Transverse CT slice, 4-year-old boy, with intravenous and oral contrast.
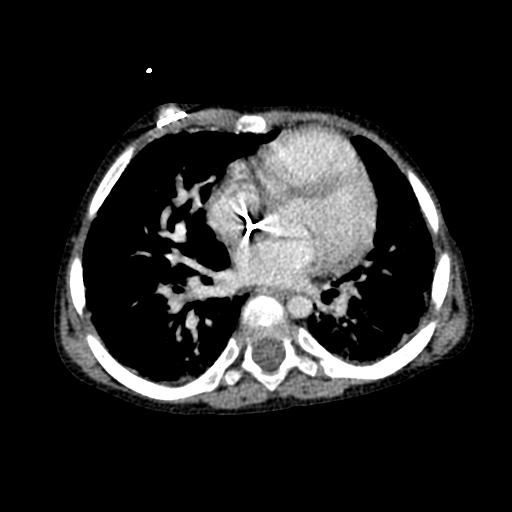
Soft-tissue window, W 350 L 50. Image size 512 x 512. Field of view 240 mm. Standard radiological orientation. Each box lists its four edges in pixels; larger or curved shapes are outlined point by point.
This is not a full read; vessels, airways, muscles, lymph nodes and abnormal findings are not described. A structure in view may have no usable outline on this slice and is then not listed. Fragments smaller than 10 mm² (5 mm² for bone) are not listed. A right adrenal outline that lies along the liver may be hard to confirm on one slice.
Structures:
- Spinal canal: left=251, top=338, right=285, bottom=369
- Right lung: outline (199, 132) (245, 134) (256, 143) (250, 151) (224, 165) (214, 166) (206, 177) (187, 186) (184, 177) (189, 167) (186, 164) (183, 163) (171, 178) (174, 194) (159, 212) (155, 233) (161, 244) (155, 251) (171, 270) (176, 268) (183, 276) (175, 282) (165, 283) (158, 279) (153, 290) (133, 298) (129, 309) (146, 297) (153, 298) (153, 307) (135, 313) (137, 318) (128, 322) (119, 338) (127, 338) (129, 345) (114, 350) (101, 334) (94, 319) (95, 313) (88, 304) (84, 248) (92, 224) (99, 217) (106, 199) (117, 196) (113, 188) (147, 146) (166, 136) (191, 136) with a hole (135, 245) (152, 251) (157, 258) (128, 258); outline (235, 296) (242, 297) (243, 301) (225, 346) (213, 362) (196, 375) (185, 375) (175, 380) (153, 380) (143, 375) (131, 363) (131, 358) (145, 347) (138, 341) (142, 332) (135, 326) (138, 321) (162, 335) (166, 328) (174, 324) (194, 333) (205, 308) (215, 301); left=168, top=205, right=188, bottom=228; outline (200, 211) (203, 214) (203, 222) (213, 233) (213, 237) (215, 240) (214, 244) (222, 245) (227, 253) (229, 262) (221, 269) (213, 269) (208, 265) (202, 263) (200, 260) (205, 255) (204, 254) (198, 253) (190, 255) (181, 249) (181, 247) (184, 247) (188, 252) (192, 251) (191, 245) (195, 244) (196, 241) (189, 235) (190, 229) (188, 226) (188, 221)
- Left lung: left=326, top=333, right=367, bottom=360; outline (358, 137) (378, 147) (406, 180) (417, 204) (417, 218) (425, 226) (433, 251) (431, 279) (421, 293) (423, 307) (417, 321) (410, 330) (392, 337) (392, 344) (384, 353) (377, 349) (374, 340) (374, 333) (387, 334) (374, 321) (368, 307) (373, 289) (369, 281) (394, 275) (387, 261) (393, 259) (388, 256) (398, 248) (398, 241) (392, 240) (385, 247) (378, 247) (374, 242) (380, 200) (366, 163) (354, 144)
- Heart: outline (306, 124) (337, 129) (349, 140) (375, 197) (372, 242) (365, 255) (340, 276) (274, 283) (258, 281) (247, 276) (234, 263) (232, 254) (211, 227) (207, 209) (229, 164) (248, 158) (261, 146) (276, 139) (282, 131)
- Esophagus: left=274, top=288, right=292, bottom=304
- Bones: left=70, top=259, right=84, bottom=313; outline (89, 335) (118, 364) (130, 373) (166, 388) (181, 388) (202, 376) (223, 353) (231, 339) (234, 340) (238, 350) (236, 356) (223, 370) (217, 384) (212, 389) (177, 399) (159, 399) (128, 387) (110, 374) (94, 355) (87, 340); outline (130, 149) (131, 154) (129, 159) (117, 179) (97, 209) (93, 213) (90, 213) (90, 206) (92, 200) (103, 179) (118, 159); left=226, top=372, right=238, bottom=383; left=236, top=116, right=265, bottom=131; outline (285, 339) (289, 341) (289, 344) (293, 350) (294, 355) (299, 359) (301, 363) (311, 362) (316, 366) (315, 373) (312, 375) (301, 369) (298, 365) (293, 365) (285, 370) (283, 377) (272, 389) (270, 389) (251, 371) (246, 369) (242, 365) (245, 360) (245, 353) (249, 346) (251, 349) (251, 359) (259, 367) (260, 373) (266, 376) (273, 376) (279, 372) (280, 366) (286, 357) (286, 350) (284, 345); left=244, top=296, right=282, bottom=326; outline (431, 323) (434, 324) (432, 333) (422, 349) (395, 371) (378, 378) (332, 377) (325, 372) (321, 364) (323, 359) (306, 350) (298, 339) (301, 328) (335, 358) (352, 366) (364, 367) (372, 366) (396, 352); outline (410, 173) (420, 182) (433, 203) (438, 220) (437, 228) (435, 230) (429, 222) (414, 191) (409, 177); left=432, top=255, right=449, bottom=307
- Skin surface: outline (170, 103) (323, 105) (356, 114) (385, 132) (408, 155) (429, 184) (462, 256) (473, 310) (472, 330) (465, 346) (450, 359) (379, 391) (334, 402) (242, 415) (155, 411) (114, 397) (76, 377) (60, 357) (53, 321) (58, 271) (72, 223) (92, 178) (117, 140) (143, 115)